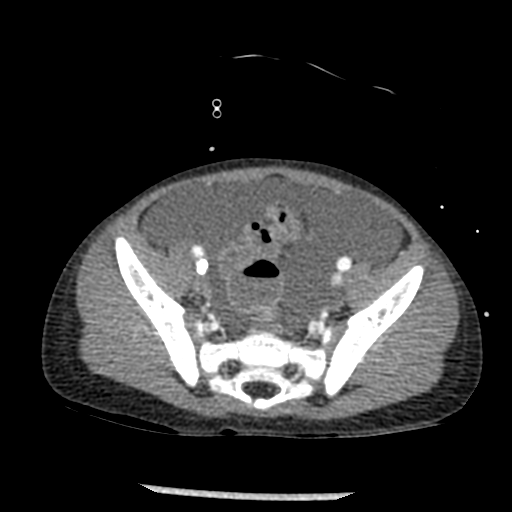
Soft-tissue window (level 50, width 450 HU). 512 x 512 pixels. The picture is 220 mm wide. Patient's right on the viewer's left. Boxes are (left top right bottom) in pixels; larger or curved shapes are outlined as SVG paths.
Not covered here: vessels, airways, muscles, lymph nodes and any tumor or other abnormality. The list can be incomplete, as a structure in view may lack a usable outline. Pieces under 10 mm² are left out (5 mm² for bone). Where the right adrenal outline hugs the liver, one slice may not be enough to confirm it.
Pediatric CT, axial slice, 3 y, boy, contrast-enhanced.
Anatomy:
Large intestine: outline M276 200H283L293 208L301 225V234L293 241L280 243L277 261L285 283L277 304L279 315L274 321L260 322L235 311L230 305L226 284L218 271V257L226 246L243 243L241 231L249 220L257 219L268 224L271 221L265 215V208Z; about 11.2 cm² on this slice. Skeleton at outline M119 237L130 245L155 283L183 308L184 327L194 347L198 370V377L193 385L189 384L175 368L164 342L155 333L157 330L128 289L116 255L115 246Z; outline M262 333L270 334L293 347L311 351L323 350L325 366L316 379L307 376L297 362L289 360L273 369L293 385L305 381L312 388L307 395L257 408L253 404L256 400H268L281 391L278 384L261 378L244 381L240 388L249 396L250 403L212 388L210 380L216 376L223 380H232L250 367L239 358L229 357L217 366L216 371L207 372L200 361L202 345L207 342L214 345L235 343Z; outline M414 266L422 268V277L409 305L366 350L362 360L338 390L330 395L326 391L324 379L333 352L348 328V320L376 300Z. Outer skin contour at outline M238 158L302 160L354 174L391 196L436 242L464 282L475 305L481 330L479 376L468 397L452 414L427 427L372 436H192L75 403L51 386L42 365L44 321L56 283L80 243L111 213L157 182L197 166Z.